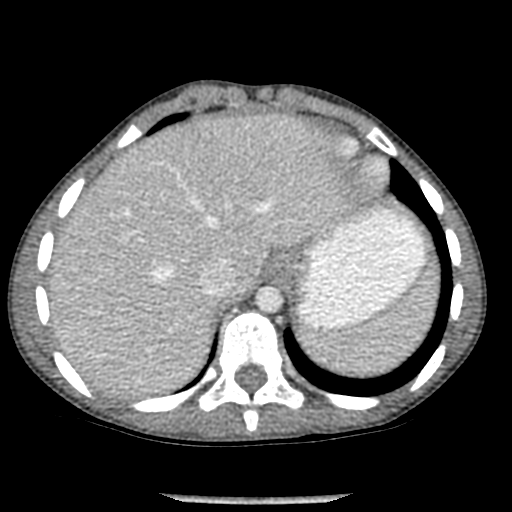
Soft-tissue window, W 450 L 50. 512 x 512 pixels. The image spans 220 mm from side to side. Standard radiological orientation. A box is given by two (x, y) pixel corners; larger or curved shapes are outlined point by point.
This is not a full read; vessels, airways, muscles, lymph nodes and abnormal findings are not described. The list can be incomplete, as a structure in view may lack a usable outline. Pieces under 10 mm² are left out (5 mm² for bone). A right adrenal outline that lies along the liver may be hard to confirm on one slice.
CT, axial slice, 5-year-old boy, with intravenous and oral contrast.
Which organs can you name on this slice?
Liver, right lung, vertebral canal, esophagus, left lung, stomach, spleen and heart.
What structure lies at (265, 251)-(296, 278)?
Esophagus.
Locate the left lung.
Outline (393, 160) (414, 180) (445, 237) (451, 269) (449, 311) (437, 346) (412, 378) (398, 387) (374, 395) (335, 393) (312, 383) (299, 372) (286, 349) (284, 333) (287, 330) (302, 353) (320, 369) (344, 378) (374, 379) (400, 367) (420, 348) (432, 328) (440, 302) (442, 265) (434, 237) (422, 219) (392, 191) (390, 163).
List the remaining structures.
Liver: outline (258, 113) (298, 114) (327, 123) (321, 149) (344, 187) (356, 198) (355, 208) (305, 241) (285, 247) (276, 246) (268, 253) (253, 286) (241, 295) (223, 300) (215, 309) (203, 363) (187, 382) (167, 393) (140, 399) (96, 393) (66, 356) (49, 306) (50, 262) (71, 210) (95, 177) (128, 148) (183, 124)
Right lung: (158, 115)-(181, 126)
Vertebral canal: (235, 363)-(267, 390)
Stomach: outline (380, 202) (399, 206) (425, 232) (430, 254) (418, 278) (400, 298) (365, 322) (336, 330) (300, 329) (294, 320) (294, 310) (302, 250) (337, 224)
Spleen: outline (434, 255) (439, 269) (439, 292) (433, 318) (419, 344) (393, 368) (372, 376) (346, 375) (315, 361) (298, 341) (298, 332) (340, 332) (376, 319) (416, 286)
Heart: outline (338, 124) (351, 128) (370, 152) (380, 153) (388, 157) (388, 179) (379, 195) (372, 198) (361, 198) (352, 193) (327, 155) (324, 149) (326, 134) (333, 126)
Bone: (36, 286)-(49, 323); (37, 232)-(53, 270); outline (56, 353) (60, 353) (78, 374) (84, 383) (86, 389) (90, 393) (88, 396) (78, 391) (62, 375) (55, 361) (54, 355); (58, 179)-(84, 216); (118, 125)-(141, 146); outline (188, 390) (192, 391) (175, 407) (167, 411) (143, 411) (136, 407) (136, 404) (148, 398) (174, 395); outline (251, 312) (265, 317) (273, 326) (277, 351) (282, 359) (281, 374) (289, 386) (303, 396) (301, 405) (294, 409) (284, 403) (255, 403) (255, 393) (268, 378) (261, 364) (250, 362) (241, 364) (233, 378) (247, 393) (246, 403) (228, 401) (209, 411) (201, 409) (200, 397) (223, 372) (219, 358) (224, 323) (227, 325) (241, 314); (204, 369)-(214, 379); (244, 410)-(258, 431); (330, 394)-(376, 410); (367, 127)-(396, 154); outline (440, 346) (444, 347) (444, 353) (439, 366) (426, 381) (416, 389) (412, 390) (411, 388) (419, 374); (420, 179)-(443, 213); (446, 229)-(461, 265); (451, 284)-(463, 319)
Body surface (skin): outline (199, 80) (298, 84) (347, 99) (388, 126) (430, 169) (457, 203) (481, 257) (486, 285) (485, 316) (479, 336) (464, 361) (436, 390) (406, 413) (381, 425) (336, 434) (227, 443) (173, 440) (132, 431) (85, 413) (47, 386) (24, 360) (8, 318) (6, 290) (16, 248) (32, 215) (58, 181) (124, 118) (160, 94)